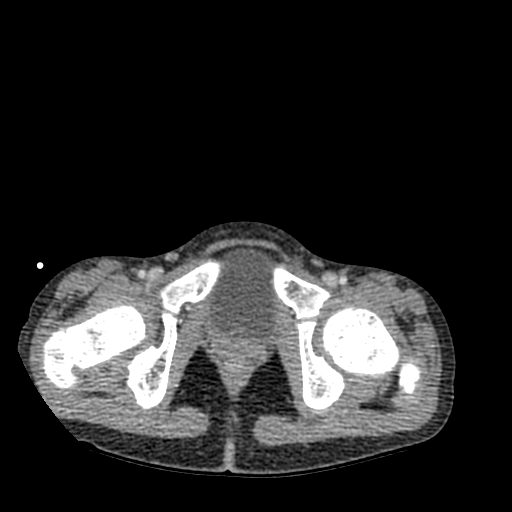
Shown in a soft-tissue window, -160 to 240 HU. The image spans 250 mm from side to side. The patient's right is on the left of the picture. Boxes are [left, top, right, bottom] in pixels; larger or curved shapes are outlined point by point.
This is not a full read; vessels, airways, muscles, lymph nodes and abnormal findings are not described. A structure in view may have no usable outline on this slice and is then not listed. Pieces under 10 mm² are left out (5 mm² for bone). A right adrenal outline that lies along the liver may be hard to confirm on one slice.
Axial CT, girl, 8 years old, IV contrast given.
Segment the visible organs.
| Label | Position |
|---|---|
| Right proximal femur | outline 115,307 131,308 140,314 144,324 142,339 131,348 87,367 73,365 71,373 75,383 70,387 61,388 51,381 43,364 43,350 48,337 58,328 79,324 |
| Urinary bladder | outline 241,247 263,252 270,258 274,268 277,325 273,336 263,342 252,342 215,331 206,313 205,303 217,281 221,259 228,252 |
| Rectum | [227, 363, 245, 384] |
| Left proximal femur | outline 348,308 368,310 380,319 397,350 397,359 389,369 373,373 352,371 339,366 330,358 324,345 325,325 335,313; outline 407,359 413,361 420,372 419,384 417,390 412,396 408,395 402,389 399,383 399,374 404,362 |
| Other bones | outline 164,313 171,314 176,320 176,343 169,366 168,383 162,399 157,404 144,408 137,403 135,395 127,383 129,375 127,367 139,353 150,346 158,348 161,345 165,329 162,317; outline 208,262 217,265 217,274 209,291 204,297 196,302 188,300 184,301 179,306 177,312 167,309 163,304 163,298 161,296 166,287 197,267; outline 278,268 284,269 292,275 308,283 316,285 329,294 319,308 319,312 317,314 309,317 305,316 298,318 295,310 282,300 275,289 275,271; outline 308,321 315,322 311,336 312,351 316,356 322,357 331,368 341,375 344,384 337,399 327,407 317,410 307,405 302,395 303,382 301,379 302,368 297,324 |
| Skin surface | outline 234,221 260,222 279,228 316,254 331,260 395,272 418,284 433,298 449,328 455,359 451,410 437,433 404,451 361,463 302,475 253,478 181,473 123,461 87,444 63,424 34,383 20,352 24,322 45,284 61,270 81,260 110,255 159,254 208,228 |